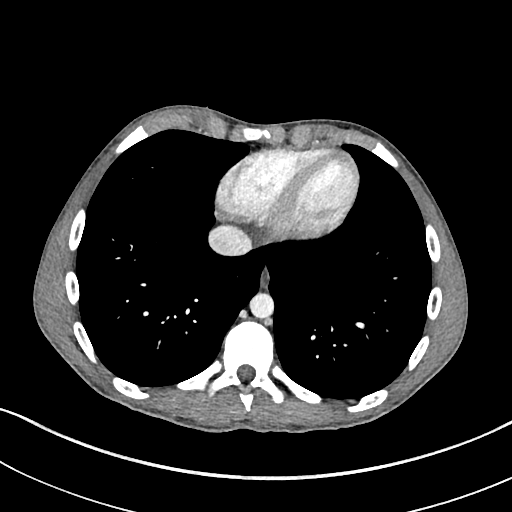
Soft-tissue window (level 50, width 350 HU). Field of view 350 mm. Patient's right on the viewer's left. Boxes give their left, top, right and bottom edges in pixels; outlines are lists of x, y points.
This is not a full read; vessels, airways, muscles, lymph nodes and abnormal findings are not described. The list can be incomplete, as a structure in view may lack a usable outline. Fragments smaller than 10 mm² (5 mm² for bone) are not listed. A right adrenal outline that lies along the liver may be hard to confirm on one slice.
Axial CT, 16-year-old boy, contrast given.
On this slice:
| Label | Position |
|---|---|
| Right lung | outline (166, 130) (183, 130) (216, 140) (238, 142) (247, 147) (247, 152) (217, 180) (213, 193) (214, 220) (207, 231) (207, 245) (217, 255) (226, 258) (237, 258) (255, 251) (259, 284) (227, 328) (219, 350) (204, 369) (176, 383) (140, 385) (111, 371) (94, 349) (80, 313) (76, 265) (88, 205) (105, 173) (129, 148) |
| Heart | outline (261, 146) (337, 146) (352, 157) (359, 175) (357, 192) (351, 208) (334, 229) (316, 238) (263, 244) (252, 229) (216, 219) (215, 194) (221, 179) (235, 164) |
| Spinal canal | left=237, top=364, right=255, bottom=381 |
| Left lung | outline (347, 144) (359, 146) (380, 158) (409, 189) (423, 221) (431, 266) (431, 287) (421, 336) (399, 374) (370, 393) (339, 398) (308, 389) (284, 370) (274, 339) (274, 299) (268, 288) (270, 273) (266, 266) (259, 269) (258, 251) (269, 244) (323, 238) (344, 222) (360, 187) (360, 171) (345, 148) with a hole (356, 321) (362, 321) (365, 327) (358, 328) (354, 324) |
| Esophagus | left=258, top=265, right=269, bottom=293 |
| Bones | left=65, top=272, right=79, bottom=303; left=69, top=210, right=84, bottom=249; outline (76, 322) (78, 322) (85, 331) (91, 344) (95, 361) (92, 361) (88, 357) (75, 336) (73, 327); outline (115, 378) (119, 378) (134, 384) (141, 392) (147, 394) (147, 397) (138, 399) (123, 394) (115, 387) (113, 383); outline (140, 126) (147, 135) (122, 151) (116, 151) (118, 146) (134, 130); outline (216, 361) (220, 364) (220, 368) (207, 379) (203, 388) (186, 390) (178, 387) (179, 383) (199, 374); outline (242, 322) (255, 322) (261, 325) (271, 337) (272, 358) (267, 376) (281, 393) (282, 400) (279, 403) (274, 400) (269, 392) (260, 386) (254, 387) (251, 384) (256, 371) (248, 363) (243, 363) (236, 370) (240, 382) (238, 384) (212, 389) (214, 381) (225, 371) (223, 357) (226, 338) (229, 332); left=240, top=394, right=252, bottom=411; left=244, top=128, right=270, bottom=139; outline (276, 366) (296, 384) (316, 394) (320, 399) (319, 401) (317, 403) (310, 403) (300, 399) (281, 379) (273, 374) (273, 369); outline (380, 390) (384, 390) (387, 393) (384, 400) (381, 403) (360, 411) (350, 411) (348, 409) (352, 406) (356, 406) (365, 396); outline (378, 143) (382, 145) (391, 154) (397, 163) (396, 165) (392, 165) (372, 151); outline (426, 336) (428, 339) (428, 345) (426, 350) (415, 366) (410, 369) (410, 357) (419, 342); left=426, top=225, right=440, bottom=261; left=428, top=288, right=442, bottom=319 |
| Skin surface | outline (176, 105) (210, 108) (255, 124) (314, 119) (352, 122) (387, 140) (417, 172) (437, 204) (457, 249) (467, 289) (467, 318) (454, 354) (405, 401) (376, 419) (342, 429) (308, 433) (235, 429) (205, 433) (139, 413) (104, 397) (49, 342) (36, 319) (33, 293) (40, 258) (56, 219) (88, 167) (125, 126) (147, 112) |